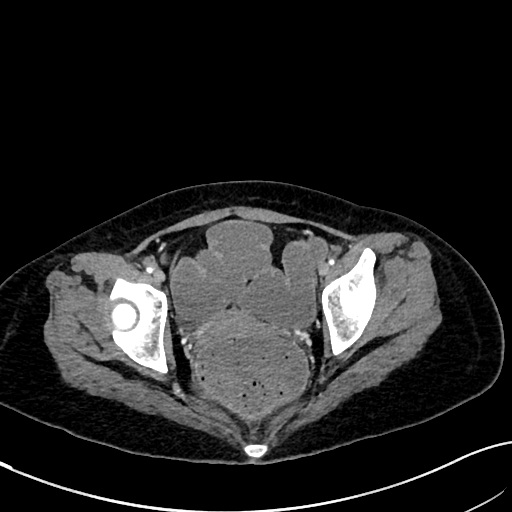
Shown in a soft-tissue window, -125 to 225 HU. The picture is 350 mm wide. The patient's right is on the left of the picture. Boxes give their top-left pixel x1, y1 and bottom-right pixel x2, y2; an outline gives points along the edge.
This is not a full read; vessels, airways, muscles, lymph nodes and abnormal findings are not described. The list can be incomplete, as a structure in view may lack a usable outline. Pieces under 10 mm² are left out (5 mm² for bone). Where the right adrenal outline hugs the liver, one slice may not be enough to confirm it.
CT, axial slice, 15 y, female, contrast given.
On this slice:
The right femoral head is at outline [120, 303, 126, 303, 131, 305, 136, 312, 135, 321, 133, 325, 128, 329, 118, 328, 111, 320, 110, 315, 112, 309]. The large intestine is at x1=160 y1=251 x2=171 y2=266; outline [233, 219, 258, 222, 270, 230, 272, 265, 282, 271, 282, 251, 289, 241, 314, 236, 326, 241, 327, 255, 314, 265, 316, 317, 310, 325, 285, 329, 236, 308, 219, 311, 203, 321, 195, 330, 197, 338, 194, 341, 179, 329, 170, 287, 171, 270, 180, 258, 190, 258, 207, 248, 206, 232, 211, 226]. Rectum: outline [255, 333, 273, 334, 298, 345, 305, 354, 309, 371, 305, 388, 295, 399, 254, 421, 246, 421, 204, 394, 194, 379, 191, 356, 194, 346, 201, 340]. Uterus and cervix: outline [231, 310, 240, 310, 263, 324, 273, 325, 284, 330, 286, 334, 282, 335, 278, 333, 258, 331, 217, 337, 205, 337, 196, 333, 198, 328, 210, 318, 221, 312, 227, 312]. Other bones: outline [119, 278, 130, 283, 148, 284, 166, 297, 167, 311, 163, 330, 163, 349, 167, 367, 165, 372, 138, 363, 114, 341, 112, 333, 116, 328, 129, 331, 137, 325, 140, 319, 140, 312, 134, 302, 124, 297, 110, 298]; x1=245 y1=445 x2=265 y2=456; outline [366, 248, 369, 248, 375, 255, 373, 264, 374, 305, 359, 337, 335, 354, 332, 351, 330, 332, 323, 310, 322, 292, 327, 285, 349, 272]. The skin surface is at outline [237, 180, 283, 182, 324, 192, 362, 206, 399, 214, 443, 239, 477, 272, 499, 313, 504, 349, 501, 369, 495, 381, 476, 397, 422, 423, 270, 465, 191, 463, 136, 455, 76, 437, 1, 406, 1, 281, 74, 236, 156, 196, 189, 186].